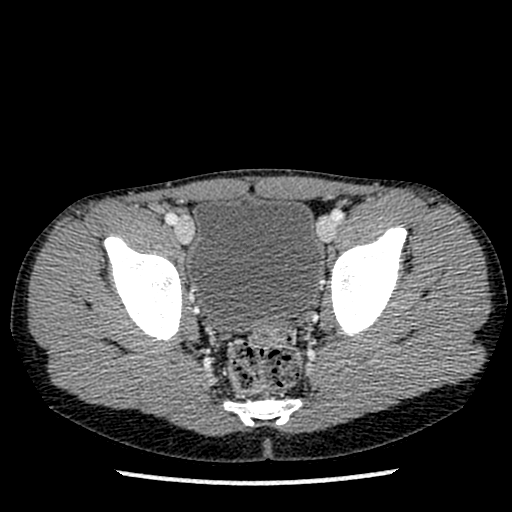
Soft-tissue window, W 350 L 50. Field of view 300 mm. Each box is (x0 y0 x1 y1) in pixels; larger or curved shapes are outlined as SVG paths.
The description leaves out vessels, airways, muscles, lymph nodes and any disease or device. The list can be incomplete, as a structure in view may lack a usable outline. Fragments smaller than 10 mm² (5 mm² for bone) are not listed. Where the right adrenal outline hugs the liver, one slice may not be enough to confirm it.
Transverse CT slice, boy, 12 years old, IV and oral contrast given.
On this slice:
Urinary bladder: outline M247 198L301 203L311 212L314 234L323 253V265L317 306L307 321L279 320L236 330L221 329L206 316L194 296L186 264L187 252L198 231L194 207Z
Rectum: outline M274 323H282L293 332V346L298 350L302 363L299 383L286 393L274 397H247L237 394L232 388L228 374L229 344L236 339H247L254 332Z
Bones: outline M109 237L120 238L129 248L140 254L164 258L177 272L181 290V314L177 330L167 339L148 334L128 313L116 288L113 268L104 244Z; (224 400 300 425); outline M391 228H403L406 232L399 254L395 285L384 308L373 322L350 334L342 328L334 312L331 288L333 268L345 252L373 243Z
Skin surface: outline M242 168H290L415 182L441 192L479 224L499 259L508 300L484 370L454 414L410 439L356 457L301 465L222 467L170 461L120 447L68 423L50 407L28 372L10 321L16 276L37 236L65 208L91 194Z